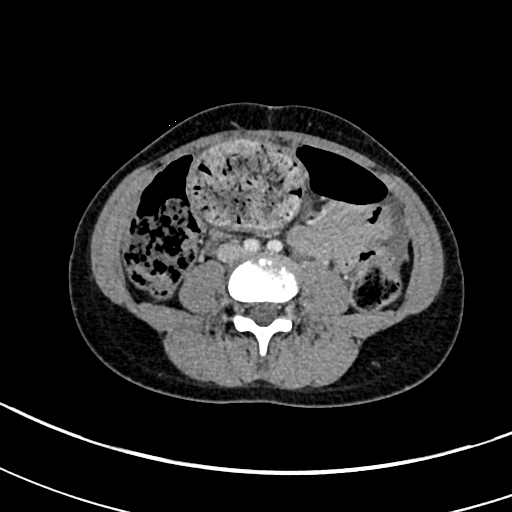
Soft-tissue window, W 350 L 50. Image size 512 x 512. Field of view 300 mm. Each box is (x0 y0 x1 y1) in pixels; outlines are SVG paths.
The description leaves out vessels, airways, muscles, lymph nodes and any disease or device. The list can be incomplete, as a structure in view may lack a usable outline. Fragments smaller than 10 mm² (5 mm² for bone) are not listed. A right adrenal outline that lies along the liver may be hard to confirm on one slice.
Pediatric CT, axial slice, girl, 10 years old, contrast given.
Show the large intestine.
Outline M240 136L311 144L338 152L378 175L386 183L389 195L370 205H353L309 191L292 221L269 233H250L209 225L199 239L195 262L172 295L165 300L152 297L130 281L121 259L124 230L140 191L158 169L177 156Z; (349 260 402 312).
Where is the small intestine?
Outline M329 201L355 207L381 203L390 207L394 220L388 241V249L394 255L391 265L378 258H369L362 261L350 276H346L320 263L302 259L286 248L284 237L289 228L294 223L310 221Z.
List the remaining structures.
- Bones: (228 257 297 302); outline M236 316L249 318L260 327H266L274 320L279 318L288 319L291 322V328L287 331L274 332L268 340L265 353L262 355L259 349V342L255 334L249 330L240 331L236 328L234 323V318Z
- Skin surface: outline M236 102L309 106L348 120L400 161L443 211L455 236L463 271V314L448 356L431 376L417 386L392 397L344 407L191 401L163 395L124 379L108 368L83 339L70 304L68 264L76 228L86 207L123 164L167 130L198 112Z